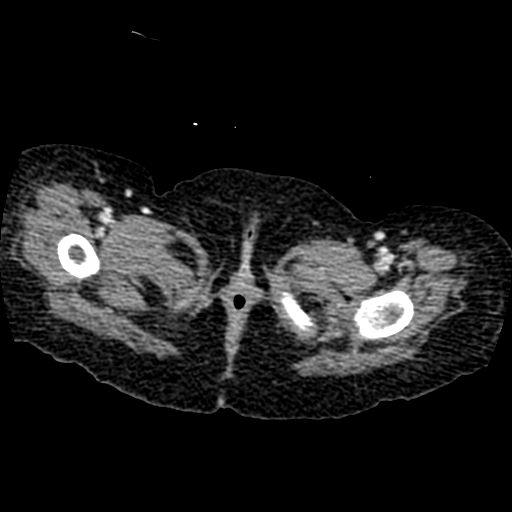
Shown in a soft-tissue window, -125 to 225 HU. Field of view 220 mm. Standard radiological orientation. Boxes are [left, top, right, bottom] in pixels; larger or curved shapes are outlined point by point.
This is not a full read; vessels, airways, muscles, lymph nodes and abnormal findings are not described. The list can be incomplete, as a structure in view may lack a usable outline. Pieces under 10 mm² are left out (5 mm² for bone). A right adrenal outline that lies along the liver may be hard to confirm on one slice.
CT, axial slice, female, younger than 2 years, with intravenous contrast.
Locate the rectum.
At [230, 291, 247, 313].
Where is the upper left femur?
At [354, 291, 412, 337]; area 3.8 cm².
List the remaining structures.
Upper right femur: [57, 235, 97, 277]; area 2.4 cm²
Remaining bones: [282, 293, 311, 328]
Body surface (skin): outline 45,144 76,144 123,156 140,165 163,185 175,184 213,169 244,168 307,180 367,217 420,204 469,212 509,238 511,245 507,299 510,303 492,351 475,371 427,394 330,419 259,419 230,412 185,412 127,395 82,369 25,343 14,332 1,304 1,207 21,158 32,148